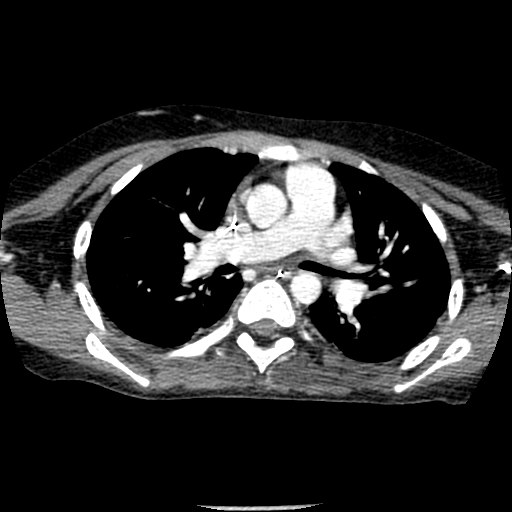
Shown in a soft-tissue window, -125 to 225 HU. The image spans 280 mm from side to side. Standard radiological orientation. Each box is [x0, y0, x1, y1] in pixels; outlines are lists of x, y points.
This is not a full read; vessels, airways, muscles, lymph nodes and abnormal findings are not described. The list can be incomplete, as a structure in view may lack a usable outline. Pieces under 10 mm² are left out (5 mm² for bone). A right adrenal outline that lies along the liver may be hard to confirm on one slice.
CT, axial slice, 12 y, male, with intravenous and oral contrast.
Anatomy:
The right lung is at outline 200,148 214,148 231,156 250,154 255,161 236,184 214,229 198,226 184,210 177,213 179,222 191,237 182,244 184,262 179,278 182,292 174,300 192,300 196,296 196,282 199,283 197,290 210,296 212,291 205,280 226,264 233,270 224,273 223,277 229,280 239,275 242,285 226,311 214,322 200,325 182,343 157,345 125,332 102,308 88,276 88,249 96,223 105,208 139,174 174,154; 59.6 cm². Heart at outline 298,160 323,166 343,185 353,220 349,249 342,257 330,261 253,264 239,259 228,248 222,232 222,219 232,194 254,170 268,164; 34.0 cm². Spinal canal: [256, 318, 274, 336]. Esophagus at [276, 269, 284, 280]. Left lung at outline 335,163 377,176 403,193 424,216 447,262 449,292 445,308 418,342 385,361 362,361 349,357 321,333 310,315 310,306 326,295 335,303 339,322 351,324 359,331 361,324 355,309 364,300 385,294 393,287 384,283 372,288 370,279 390,275 384,268 384,261 391,253 398,234 388,235 381,221 377,237 384,245 377,250 377,260 369,263 359,259 352,209 341,181 330,168; 42.7 cm². Bones at outline 85,222 89,224 91,229 89,242 86,249 78,257 76,257 74,255 76,236 78,230; outline 79,283 82,283 84,285 97,307 103,329 100,329 95,325 85,312 80,301 79,294 75,290 76,285; outline 90,333 92,333 119,362 136,375 145,378 148,381 148,384 145,386 142,385 117,366 108,361 97,358 90,353 86,346 86,338; outline 138,165 141,167 133,178 119,190 112,193 112,188 114,184 132,168; outline 230,318 232,320 232,326 230,330 220,339 210,344 200,354 173,354 177,350 189,344 192,344 217,330; outline 243,333 246,333 254,342 253,345 262,351 273,348 278,340 286,337 292,340 293,345 289,349 274,358 262,371 260,371 255,361 237,342 238,337; outline 271,279 274,280 284,291 285,297 290,303 295,318 293,323 288,326 283,326 270,317 262,317 249,323 241,321 238,318 238,310 245,297 255,285; outline 287,145 291,146 294,149 298,155 297,158 277,159 267,155 261,157 259,155 259,153 263,149 267,150 269,148; [360, 162, 375, 173]; outline 459,338 465,339 469,343 470,348 464,356 456,361 444,364 436,368 400,391 397,391 395,389 397,385 403,385 414,380 437,361 443,361 448,359 450,356 447,355 444,357 443,354 448,347; outline 431,337 436,337 438,339 435,347 419,363 411,367 403,368 402,366 411,351; outline 424,205 431,209 441,222 446,235 445,239 441,239 434,231 424,213; outline 458,280 460,281 462,286 462,299 456,315 452,318 449,314 449,297 453,284. Skin surface at outline 168,104 205,104 296,118 386,124 437,140 491,167 510,211 510,301 491,355 469,395 456,403 395,405 249,398 154,400 124,395 80,381 47,379 30,370 20,354 1,301 1,211 12,183 27,167 86,130 128,112.